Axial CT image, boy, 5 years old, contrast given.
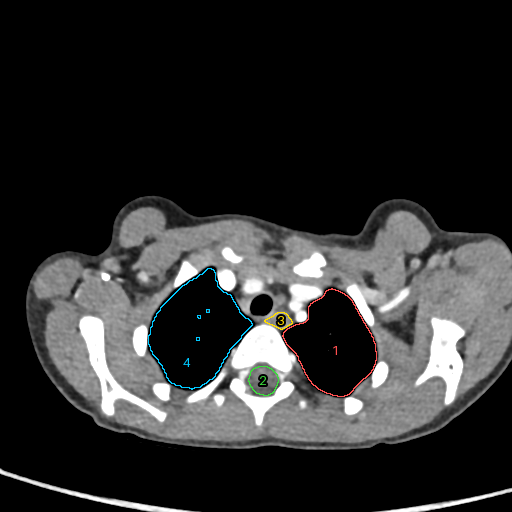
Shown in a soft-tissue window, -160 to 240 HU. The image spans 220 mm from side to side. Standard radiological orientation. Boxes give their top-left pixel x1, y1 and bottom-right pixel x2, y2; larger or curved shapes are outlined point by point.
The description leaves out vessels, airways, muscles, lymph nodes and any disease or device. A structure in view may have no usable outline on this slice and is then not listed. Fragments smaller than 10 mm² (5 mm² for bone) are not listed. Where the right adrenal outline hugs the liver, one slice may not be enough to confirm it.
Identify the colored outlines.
1: left lung
2: spinal canal
3: esophagus
4: right lung
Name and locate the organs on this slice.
Spinal canal: x1=248 y1=366 x2=278 y2=395. The right lung is at outline [207, 268, 214, 270, 217, 285, 231, 295, 239, 311, 252, 325, 229, 350, 215, 376, 200, 387, 191, 389, 168, 380, 150, 350, 148, 335, 160, 307, 182, 285]. The left lung is at outline [331, 288, 352, 300, 373, 337, 376, 351, 371, 372, 344, 396, 326, 393, 313, 385, 282, 336, 287, 328, 304, 322, 308, 318, 310, 303]. Esophagus: x1=264 y1=312 x2=292 y2=329. Skeleton at outline [85, 316, 98, 318, 103, 324, 105, 362, 114, 380, 130, 394, 163, 412, 165, 417, 162, 421, 141, 406, 120, 397, 116, 398, 113, 402, 112, 414, 109, 415, 102, 409, 100, 379, 89, 360, 89, 352, 79, 326, 80, 320]; x1=133 y1=325 x2=147 y2=355; x1=153 y1=383 x2=169 y2=400; x1=174 y1=261 x2=197 y2=286; outline [222, 372, 223, 376, 206, 397, 192, 402, 188, 401, 188, 398, 191, 395, 206, 387, 214, 381]; x1=215 y1=396 x2=223 y2=405; x1=222 y1=247 x2=241 y2=263; outline [235, 378, 243, 382, 245, 386, 244, 392, 246, 394, 259, 398, 267, 398, 273, 396, 282, 382, 291, 383, 293, 389, 286, 397, 277, 401, 265, 411, 263, 414, 262, 421, 258, 425, 256, 423, 256, 419, 252, 409, 230, 388, 230, 384]; x1=232 y1=325 x2=294 y2=372; x1=293 y1=252 x2=325 y2=277; x1=299 y1=400 x2=305 y2=408; x1=345 y1=397 x2=362 y2=414; x1=347 y1=284 x2=373 y2=325; x1=372 y1=362 x2=387 y2=387; outline [432, 318, 450, 321, 460, 327, 464, 332, 455, 343, 455, 349, 462, 361, 462, 370, 454, 397, 449, 403, 445, 402, 447, 385, 440, 375, 433, 375, 419, 384, 416, 383, 418, 378, 425, 371, 430, 360, 430, 349, 433, 338]. Outer skin contour at outline [144, 197, 164, 198, 199, 214, 249, 215, 325, 232, 351, 231, 380, 205, 404, 200, 417, 204, 448, 228, 485, 233, 504, 240, 510, 243, 511, 250, 510, 369, 441, 428, 404, 443, 363, 450, 258, 447, 194, 451, 159, 446, 105, 429, 69, 402, 44, 371, 28, 328, 26, 295, 32, 276, 45, 260, 63, 252, 97, 250, 107, 241, 123, 208].